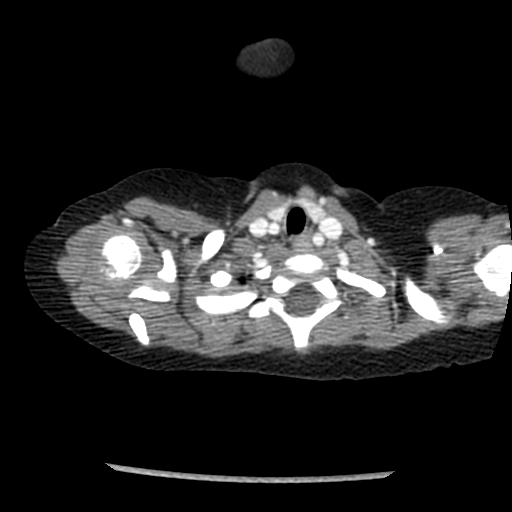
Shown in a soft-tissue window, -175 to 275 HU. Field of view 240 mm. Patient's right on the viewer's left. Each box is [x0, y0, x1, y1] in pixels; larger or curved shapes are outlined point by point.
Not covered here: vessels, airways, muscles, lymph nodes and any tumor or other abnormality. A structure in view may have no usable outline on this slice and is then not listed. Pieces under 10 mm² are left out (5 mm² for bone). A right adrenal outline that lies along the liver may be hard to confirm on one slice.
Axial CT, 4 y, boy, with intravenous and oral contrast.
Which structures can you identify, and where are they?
Spinal canal: [287, 286, 320, 315]. Esophagus at [293, 231, 312, 251]. Bones at [102, 235, 141, 278]; [129, 285, 169, 301]; [129, 313, 148, 344]; [157, 250, 175, 282]; [196, 291, 256, 314]; [201, 230, 224, 260]; [210, 270, 231, 289]; outline 325,277 330,280 335,288 337,293 335,298 340,303 333,311 311,328 305,346 297,347 294,344 290,327 282,317 271,308 268,310 267,315 261,317 250,316 250,309 269,297 279,299 283,304 283,311 292,317 302,318 312,315 318,308 327,302 327,298 313,284 313,282 319,281; [255, 266, 270, 278]; [272, 276, 295, 294]; [285, 254, 323, 273]; outline 338,268 346,269 349,272 355,273 376,282 384,288 384,294 378,298 362,287 351,285 343,281 337,275; outline 408,280 412,282 420,291 427,294 433,299 441,314 444,316 443,319 445,321 437,322 430,319 426,319 411,306 406,294 406,282; [474, 244, 511, 296]. Skin surface: outline 283,163 314,166 348,186 375,195 417,186 458,188 490,200 510,213 510,304 489,353 470,364 370,379 308,380 257,373 160,371 126,363 101,351 53,320 34,299 24,271 26,250 41,230 75,202 128,176 154,168 246,177; [244, 41, 290, 76].